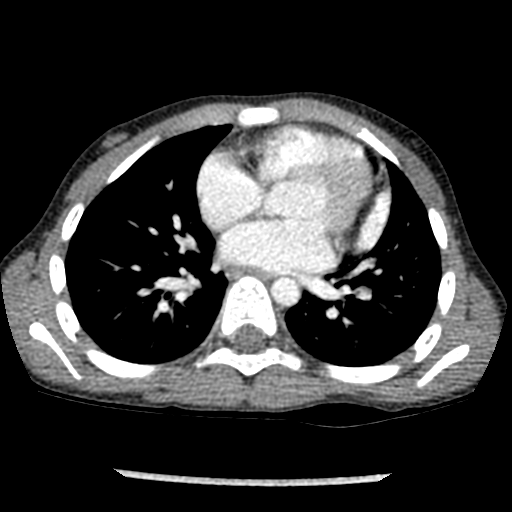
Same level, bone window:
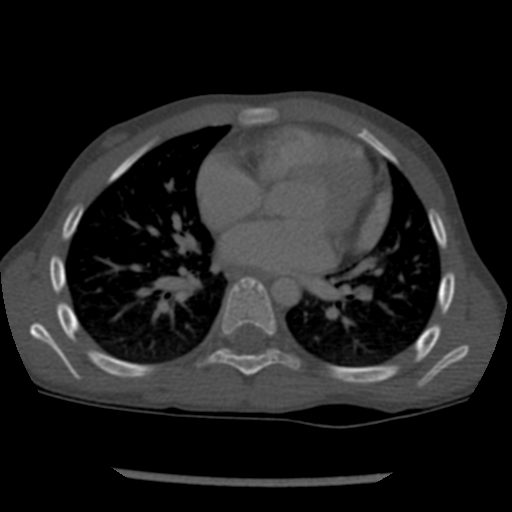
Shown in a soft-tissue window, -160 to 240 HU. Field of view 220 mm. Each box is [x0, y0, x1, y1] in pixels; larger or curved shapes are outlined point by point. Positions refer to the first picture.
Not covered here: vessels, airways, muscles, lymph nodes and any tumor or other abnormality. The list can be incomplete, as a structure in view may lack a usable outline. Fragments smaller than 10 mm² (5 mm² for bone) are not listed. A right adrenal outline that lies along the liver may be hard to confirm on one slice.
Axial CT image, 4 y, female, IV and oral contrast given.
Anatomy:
Right lung at outline 224,125 229,126 228,132 202,160 195,178 199,217 213,239 209,270 215,275 222,274 226,281 219,309 206,335 186,353 157,362 117,357 87,332 74,310 66,278 66,257 72,237 89,205 147,152 175,136 207,126 with a hole 175,212 182,220 183,230 198,242 198,253 182,255 177,252 171,224 171,216 with a hole 180,266 195,274 202,287 183,306 175,306 172,319 161,315 154,321 151,314 158,299 157,293 141,299 135,292 162,275 175,275. Heart at outline 283,125 314,126 361,144 375,156 387,181 389,211 378,239 355,257 324,273 308,275 260,263 234,264 213,238 200,210 199,177 208,155. The spinal canal is at [234, 326, 264, 351]. Esophagus at [243, 265, 267, 277]. Left lung: outline 389,164 402,173 421,202 437,245 440,274 435,303 414,341 390,357 377,363 349,365 326,361 296,340 288,327 286,314 301,301 313,298 323,302 323,314 328,320 339,320 347,329 354,324 344,313 348,297 362,302 373,298 373,289 369,285 353,285 352,280 362,274 379,276 384,271 380,256 374,249 390,219 393,194. Bones at outline 34,322 40,323 48,331 72,367 80,376 79,379 73,375 61,358 47,343 39,339 36,339 30,334 29,327; [49, 256, 65, 292]; [56, 303, 78, 341]; [62, 204, 83, 239]; outline 91,350 101,352 118,360 141,366 146,366 150,369 141,377 117,376 108,373 97,366 88,355 88,352; outline 150,141 153,141 152,144 121,174 111,181 108,180 111,173 125,159; outline 222,348 226,348 236,355 258,355 265,353 268,349 276,349 297,358 300,363 297,369 282,363 271,363 256,372 247,375 236,367 226,363 214,362 205,363 199,366 197,365 198,363 203,362 211,354; [221, 277, 275, 335]; [239, 108, 277, 124]; [332, 365, 397, 383]; outline 363,128 365,128 372,134 395,156 397,163 381,154 370,144 357,136 357,134; outline 435,324 440,328 440,335 435,345 426,356 421,360 416,361 416,341 426,329; outline 465,344 468,346 468,352 465,356 443,368 425,384 421,386 417,384 418,381 444,355 453,349; [429, 209, 447, 247]; [438, 272, 455, 313]. The skin surface is at outline 284,92 333,94 368,105 414,131 439,159 472,244 505,301 494,347 469,392 444,406 402,411 331,404 279,413 207,412 98,405 60,395 37,382 22,359 1,305 0,261 1,256 36,223 81,153 114,126 173,102 206,95.